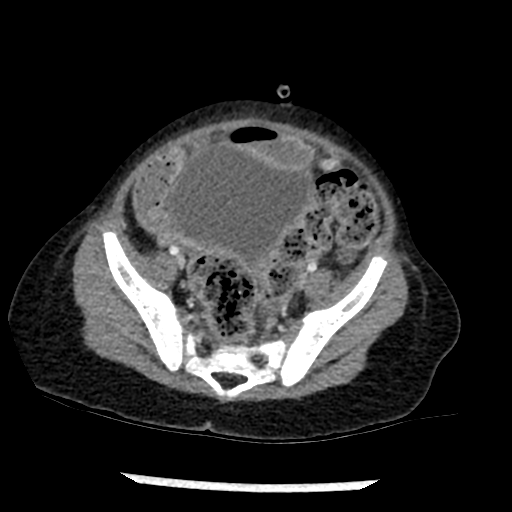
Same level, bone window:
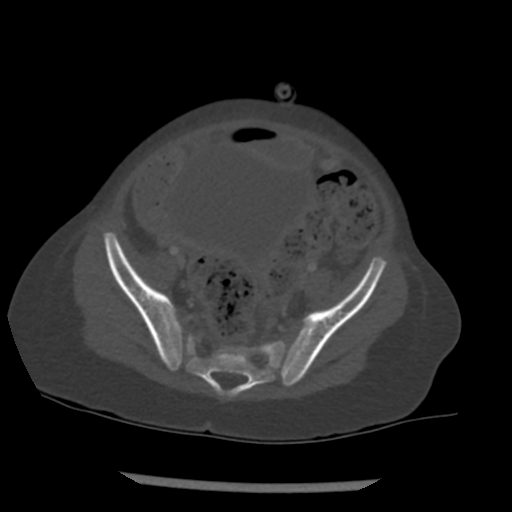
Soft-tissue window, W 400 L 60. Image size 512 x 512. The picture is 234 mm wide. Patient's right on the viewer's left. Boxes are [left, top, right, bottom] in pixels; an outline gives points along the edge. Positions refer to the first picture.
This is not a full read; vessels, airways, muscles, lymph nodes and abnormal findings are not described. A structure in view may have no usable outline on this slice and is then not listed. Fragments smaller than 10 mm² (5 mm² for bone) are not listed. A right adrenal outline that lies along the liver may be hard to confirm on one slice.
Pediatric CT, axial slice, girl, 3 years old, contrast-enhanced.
Outlined structures:
The small intestine is at outline 252,123 293,132 316,148 317,157 334,156 340,164 322,170 314,164 306,169 296,169 272,163 229,140 202,143 185,157 163,200 163,215 177,237 164,245 155,242 138,223 132,208 132,188 141,167 168,147. Large intestine at outline 200,251 214,252 225,257 217,259 212,262 202,273 198,280 195,282 191,282 185,275 185,268 190,258 196,252; outline 340,166 354,168 372,187 379,211 377,235 358,251 351,263 338,264 330,253 314,259 306,267 299,287 286,305 268,317 261,317 258,314 259,279 253,265 267,255 307,209 313,177. The urinary bladder is at outline 211,143 232,144 274,166 300,170 309,180 310,194 304,209 256,259 193,243 181,236 166,216 166,199 185,162 198,149. The rectum is at outline 225,258 235,259 243,264 251,272 256,283 252,335 246,341 233,344 222,343 211,335 204,322 199,301 199,287 203,276 211,266. The bones are at outline 106,232 115,234 128,261 137,273 154,289 165,294 173,305 176,319 181,327 182,343 181,362 176,369 171,370 161,359 145,322 114,279 104,246 103,235; outline 189,335 193,338 194,355 201,360 211,358 213,354 221,349 250,348 278,341 283,342 285,350 279,367 270,368 274,376 273,379 229,396 226,393 219,394 203,378 187,369 187,363 194,356 189,354 186,349 with a hole 252,352 263,352 268,356 269,362 265,370 255,371 254,367 248,362 246,357 with a hole 221,370 241,373 248,380 225,392 210,375 212,371; outline 374,258 380,258 384,266 363,307 332,334 304,375 291,385 285,385 280,374 281,367 290,346 304,324 303,319 309,313 327,309 346,297 358,285. Skin surface at outline 236,99 278,104 290,102 329,116 365,145 391,180 415,243 448,288 459,316 455,342 422,400 406,415 352,433 294,443 236,441 130,423 110,413 48,393 28,370 12,330 10,308 18,283 36,253 91,200 119,164 149,136 192,110.